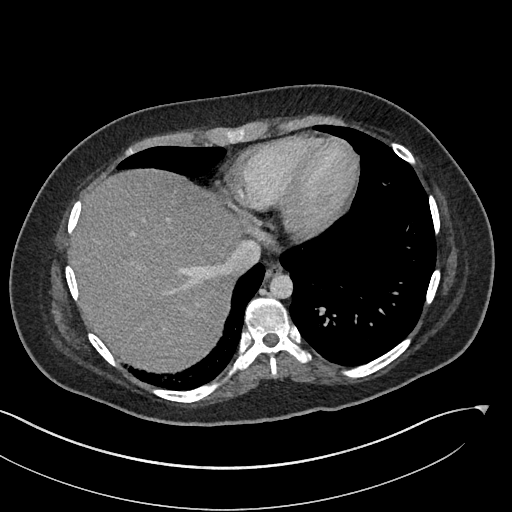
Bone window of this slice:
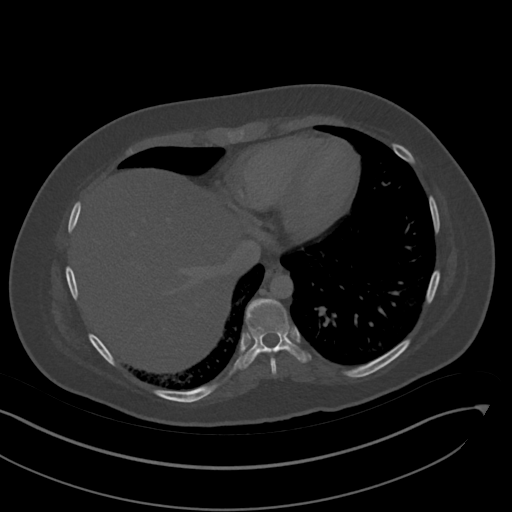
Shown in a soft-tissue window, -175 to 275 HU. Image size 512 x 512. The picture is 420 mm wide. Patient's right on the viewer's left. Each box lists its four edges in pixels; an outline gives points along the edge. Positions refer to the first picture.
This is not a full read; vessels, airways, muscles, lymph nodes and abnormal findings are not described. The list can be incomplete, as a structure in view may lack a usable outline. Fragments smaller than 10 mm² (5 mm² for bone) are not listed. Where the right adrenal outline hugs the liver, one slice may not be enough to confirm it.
Pediatric CT, axial slice, 15 y, boy, with contrast.
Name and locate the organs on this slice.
[{"structure": "liver", "location": ["outline (133, 169) (172, 172) (208, 190) (239, 218) (242, 228) (241, 237) (225, 262) (179, 268) (188, 277) (187, 289) (219, 276) (230, 276) (234, 281) (229, 310) (214, 345) (194, 364) (170, 373) (153, 373) (132, 367) (103, 343) (82, 311) (70, 259) (70, 241) (78, 226) (85, 195) (111, 176)"]},
{"structure": "right lung", "location": ["outline (154, 146) (219, 146) (224, 148) (226, 153) (213, 175) (204, 182) (198, 182) (171, 171) (152, 167) (118, 168) (119, 163) (125, 158)", "outline (255, 265) (259, 267) (259, 288) (245, 308) (241, 335) (235, 353) (220, 373) (207, 383) (184, 390) (155, 386) (140, 380) (133, 374) (134, 369) (157, 374) (174, 374) (195, 364) (208, 354) (222, 335) (236, 281)"]},
{"structure": "heart", "location": ["outline (305, 133) (327, 134) (344, 141) (357, 156) (359, 171) (347, 211) (317, 235) (293, 243) (286, 235) (276, 208) (257, 211) (243, 205) (230, 193) (224, 175) (231, 162) (251, 145)"]},
{"structure": "vertebral canal", "location": ["left=263, top=332, right=278, bottom=346"]},
{"structure": "esophagus", "location": ["left=266, top=264, right=281, bottom=277"]},
{"structure": "left lung", "location": ["outline (324, 126) (362, 132) (382, 142) (404, 160) (413, 169) (427, 197) (433, 225) (435, 264) (413, 328) (384, 353) (356, 365) (343, 365) (327, 359) (304, 338) (290, 314) (294, 282) (280, 261) (285, 252) (311, 240) (318, 242) (329, 228) (350, 212) (358, 190) (362, 170) (359, 153) (348, 140) (320, 129) with a hole (394, 290) (400, 293) (397, 296) (389, 293) with a hole (320, 305) (326, 308) (329, 317) (332, 313) (336, 315) (334, 326) (330, 323) (325, 327) (322, 325) (325, 319) (314, 309) with a hole (378, 307) (384, 311) (385, 316) (377, 310) with a hole (355, 313) (358, 315) (357, 324) (353, 322)"]},
{"structure": "bone", "location": ["outline (68, 266) (73, 271) (76, 280) (78, 294) (75, 299) (70, 291) (66, 279) (66, 268)", "outline (77, 202) (79, 202) (81, 206) (80, 213) (76, 224) (70, 232) (68, 231) (68, 221) (70, 218) (71, 211)", "outline (89, 334) (93, 334) (96, 336) (106, 347) (113, 358) (113, 365) (95, 348) (89, 339)", "outline (215, 384) (215, 387) (207, 395) (191, 402) (182, 402) (166, 399) (154, 392) (155, 390) (186, 392) (202, 386) (212, 386)", "outline (260, 298) (274, 299) (281, 305) (285, 311) (289, 329) (291, 330) (295, 327) (299, 334) (298, 342) (294, 336) (291, 336) (289, 330) (287, 333) (288, 339) (300, 351) (308, 354) (310, 357) (303, 362) (284, 349) (276, 352) (260, 352) (246, 367) (237, 367) (230, 373) (237, 359) (254, 344) (255, 341) (251, 336) (245, 342) (247, 345) (245, 349) (243, 351) (240, 350) (242, 335) (250, 332) (246, 321) (247, 308) (252, 301) with a hole (268, 331) (274, 331) (280, 339) (272, 348) (266, 346) (261, 340)", "left=270, top=358, right=276, bottom=373", "outline (405, 340) (409, 340) (409, 343) (406, 348) (398, 356) (379, 369) (367, 375) (359, 377) (352, 377) (345, 373) (360, 366) (368, 364) (379, 358)", "outline (393, 144) (397, 144) (405, 148) (411, 154) (413, 161) (408, 161) (398, 155) (393, 148)", "outline (435, 271) (439, 272) (439, 281) (433, 298) (430, 302) (428, 302) (428, 287) (432, 275)", "outline (430, 196) (433, 198) (435, 202) (439, 218) (439, 228) (437, 232) (435, 229) (432, 212) (430, 208)"]},
{"structure": "body surface (skin)", "location": ["outline (301, 84) (354, 88) (397, 105) (430, 130) (468, 179) (489, 222) (494, 265) (487, 308) (467, 348) (442, 367) (368, 401) (331, 411) (313, 411) (285, 419) (237, 425) (172, 425) (149, 421) (65, 389) (47, 377) (31, 359) (20, 339) (12, 315) (9, 282) (12, 256) (22, 225) (36, 195) (58, 163) (98, 129) (145, 108)"]}]